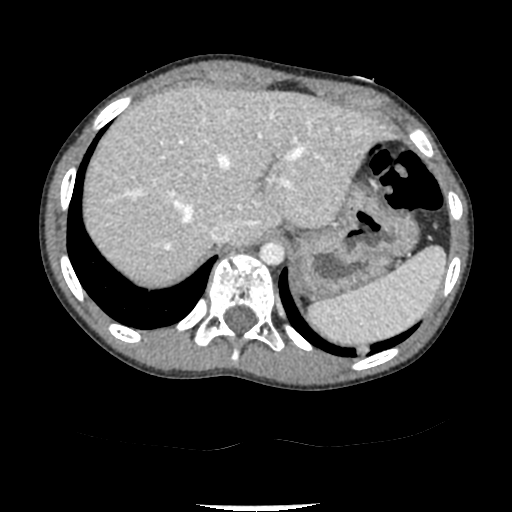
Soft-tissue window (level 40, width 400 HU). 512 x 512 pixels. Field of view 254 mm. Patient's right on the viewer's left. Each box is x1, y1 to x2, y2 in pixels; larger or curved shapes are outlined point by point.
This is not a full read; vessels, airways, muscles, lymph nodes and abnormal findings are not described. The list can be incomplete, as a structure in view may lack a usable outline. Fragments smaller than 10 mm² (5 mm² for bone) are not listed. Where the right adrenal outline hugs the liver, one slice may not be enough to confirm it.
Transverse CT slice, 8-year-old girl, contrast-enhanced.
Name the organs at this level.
Spinal canal, right lung, left lung, liver, spleen, stomach and large intestine.
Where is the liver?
Outline [195, 86, 307, 94, 364, 114, 398, 138, 379, 140, 368, 148, 349, 183, 337, 215, 325, 226, 304, 228, 282, 224, 266, 230, 246, 244, 212, 244, 176, 278, 145, 287, 115, 267, 90, 236, 83, 219, 86, 174, 103, 136, 129, 110, 161, 92].
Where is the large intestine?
Outline [379, 142, 397, 149, 410, 148, 422, 158, 441, 187, 445, 204, 440, 211, 427, 214, 398, 211, 386, 204, 369, 183, 361, 167, 369, 149].
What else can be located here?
- Spinal canal: x1=224 y1=304 x2=256 y2=333
- Right lung: outline [79, 173, 83, 175, 79, 204, 83, 229, 99, 255, 132, 286, 148, 293, 167, 290, 185, 282, 209, 260, 212, 261, 203, 292, 186, 315, 168, 325, 144, 329, 115, 319, 90, 296, 68, 254, 68, 211]
- Left lung: outline [282, 273, 285, 274, 287, 279, 287, 289, 289, 291, 289, 295, 299, 315, 307, 326, 328, 344, 332, 344, 339, 348, 350, 348, 353, 350, 353, 354, 337, 355, 335, 353, 331, 353, 311, 343, 299, 331, 296, 330, 288, 318, 288, 314, 284, 308, 284, 304, 280, 296, 280, 287, 278, 284]; x1=372 y1=333 x2=407 y2=351
- Spleen: outline [430, 245, 440, 246, 445, 253, 443, 272, 429, 305, 406, 329, 376, 341, 347, 345, 326, 337, 309, 320, 306, 310, 310, 304, 368, 284]
- Stomach: outline [356, 179, 391, 214, 414, 217, 420, 230, 419, 241, 408, 254, 377, 277, 329, 295, 306, 297, 296, 290, 294, 284, 293, 237, 299, 232, 322, 230, 334, 222]
- Bones: x1=60 y1=168 x2=75 y2=209; outline [64, 256, 69, 261, 82, 290, 83, 297, 80, 300, 74, 295, 68, 287, 61, 271, 61, 259]; outline [122, 98, 129, 98, 127, 106, 102, 126, 96, 128, 94, 123, 99, 114, 112, 102]; x1=109 y1=324 x2=140 y2=342; outline [201, 300, 205, 302, 206, 306, 206, 311, 204, 315, 191, 327, 183, 330, 178, 329, 178, 324, 194, 309]; outline [238, 255, 249, 256, 259, 261, 269, 273, 274, 297, 269, 315, 271, 325, 283, 343, 279, 350, 257, 338, 244, 336, 259, 321, 255, 311, 245, 303, 235, 303, 227, 307, 222, 314, 233, 335, 214, 336, 205, 345, 199, 345, 195, 340, 198, 329, 210, 315, 209, 292, 216, 268, 222, 260]; x1=286 y1=326 x2=311 y2=350; outline [391, 349, 397, 350, 396, 354, 383, 363, 359, 370, 353, 367, 356, 363, 363, 359]; x1=410 y1=130 x2=432 y2=156; x1=444 y1=257 x2=460 y2=294; x1=448 y1=192 x2=462 y2=219
- Skin surface: outline [218, 53, 367, 78, 403, 99, 435, 134, 469, 197, 473, 215, 473, 253, 465, 285, 447, 323, 431, 345, 409, 364, 369, 381, 320, 390, 286, 389, 235, 377, 161, 377, 132, 367, 105, 350, 82, 329, 56, 295, 42, 260, 39, 214, 46, 177, 65, 141, 100, 102, 122, 86, 176, 60]